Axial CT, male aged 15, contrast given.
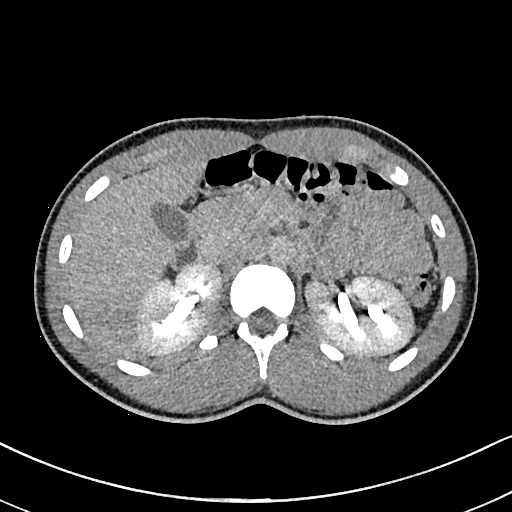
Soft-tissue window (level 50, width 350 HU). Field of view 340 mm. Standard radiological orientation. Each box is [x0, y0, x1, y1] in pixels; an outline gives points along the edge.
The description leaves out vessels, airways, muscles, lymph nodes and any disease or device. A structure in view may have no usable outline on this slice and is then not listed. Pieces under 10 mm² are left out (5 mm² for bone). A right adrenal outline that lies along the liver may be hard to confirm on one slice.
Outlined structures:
| Label | Position |
|---|---|
| Vertebral canal | [250, 311, 274, 335] |
| Liver | outline 190,161 201,161 203,167 183,198 174,203 156,197 147,206 146,212 155,230 177,249 163,274 143,288 135,306 135,341 151,357 147,364 139,364 106,350 82,325 71,293 71,263 76,239 88,210 108,188 160,166 |
| Gallbladder | [149, 199, 190, 243] |
| Pancreas | outline 249,192 264,192 271,197 280,216 280,224 276,229 244,231 222,236 202,231 196,225 194,212 200,204 215,198 |
| Duodenum | outline 192,238 196,238 198,240 201,256 196,261 192,261 176,271 174,270 171,265 176,258 179,246 |
| Small bowel | outline 260,184 267,187 282,185 293,194 326,190 340,200 348,200 361,192 398,191 404,197 403,208 414,210 421,221 431,266 427,271 414,273 401,282 361,271 315,268 290,239 276,202 268,192 258,188 |
| Large bowel | outline 239,149 251,152 270,149 314,161 346,162 381,174 395,189 363,190 348,198 340,198 327,189 294,192 283,184 269,186 254,178 233,186 208,188 203,180 206,162; [403, 273, 431, 307] |
| Right kidney | outline 194,262 211,263 221,274 222,289 217,309 206,329 193,342 167,355 151,355 141,348 136,334 139,301 151,284 165,278 173,284 179,271 |
| Left kidney | outline 359,276 374,276 388,282 400,292 411,310 411,336 402,347 391,353 378,357 357,357 343,351 327,337 308,308 306,285 319,282 335,301 341,318 353,335 356,336 360,331 362,316 383,328 386,324 384,310 376,304 362,305 353,294 352,280 |
| Bone | [59, 235, 71, 263]; outline 65,305 69,306 74,313 80,329 82,331 81,337 78,337 66,323 63,316 63,308; outline 103,176 105,176 108,179 108,184 97,195 87,201 85,199 86,192 97,180; [117, 360, 149, 376]; [199, 335, 217, 350]; outline 255,264 277,267 289,278 294,290 294,302 291,311 285,317 276,315 263,305 245,317 234,311 230,301 231,285 234,278 243,268; outline 242,322 245,322 247,324 248,331 251,335 256,335 260,339 263,339 269,335 273,335 280,324 284,323 286,325 287,334 275,343 270,350 266,366 266,376 264,378 260,376 259,364 253,348 237,332 239,325; outline 322,343 326,343 334,347 342,354 343,357 340,360 330,359 321,350 320,345; outline 414,347 417,349 417,352 410,362 394,371 389,369 389,365 398,356; [390, 167, 407, 185]; [431, 215, 444, 237]; [442, 277, 455, 310] |
| Body surface (skin) | outline 306,115 351,118 391,134 427,163 459,207 475,246 477,298 467,334 448,365 425,388 398,407 370,419 339,425 307,421 268,405 253,405 198,423 161,421 129,411 82,382 48,345 38,323 34,303 34,267 40,237 54,203 73,176 108,145 158,122 197,117 283,118 |